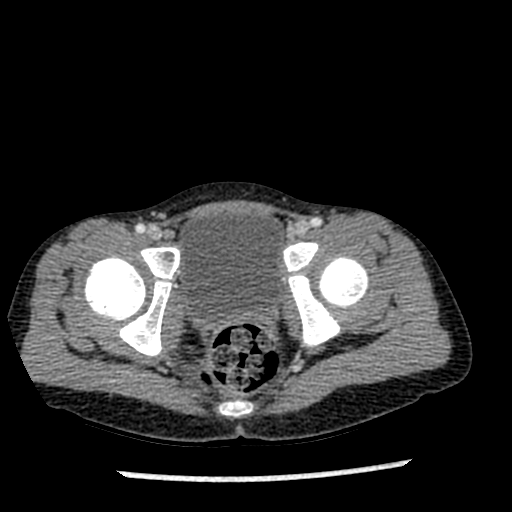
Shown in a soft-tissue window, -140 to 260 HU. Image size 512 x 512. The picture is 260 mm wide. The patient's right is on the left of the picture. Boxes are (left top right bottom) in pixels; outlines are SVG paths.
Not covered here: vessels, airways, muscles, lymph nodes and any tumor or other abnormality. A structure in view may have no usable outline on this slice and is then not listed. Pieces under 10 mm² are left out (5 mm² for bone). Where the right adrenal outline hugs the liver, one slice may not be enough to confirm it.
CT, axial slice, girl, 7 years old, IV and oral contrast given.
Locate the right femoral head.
Outline M108 258L127 262L139 274L144 285V298L141 305L135 312L124 318L113 319L97 313L90 306L85 296L88 272L96 263Z; 7.5 cm².
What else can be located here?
Urinary bladder: outline M226 213L266 216L281 227V300L274 306L238 311L206 327H197L190 317L183 284L182 234L188 223L196 218Z; 25.2 cm²
Rectum: outline M232 321H249L268 329L278 339L283 358L281 371L274 381L260 392L240 399L209 395L201 391L196 382V373L214 331L220 325Z; 13.7 cm²
Left femoral head: outline M339 258H349L354 260L363 268L367 276V288L365 293L356 303L347 307H341L331 303L322 294L319 288L320 278L325 268L329 263Z; 4.8 cm²
Other bones: outline M157 281L169 282L171 286L163 310L160 327L161 349L155 355H147L124 341L119 335V331L148 310L153 297L154 285Z; outline M161 247H174L179 251V263L170 279L154 275L141 254V251L147 248Z; (220 401 251 415); outline M300 242L315 243L317 244V250L306 265L294 271H288V268L284 260L283 252L287 247Z; outline M294 275H302L307 278L311 294L326 309L339 326V331L336 334L315 345L307 344L303 338L302 320L288 281V279Z
Skin surface: outline M211 182H251L311 202L361 208L380 214L410 231L434 257L467 326L471 362L465 376L443 391L371 421L325 435L288 441H164L99 425L50 404L29 374L10 324L12 298L30 256L45 239L78 220L143 208L193 186Z